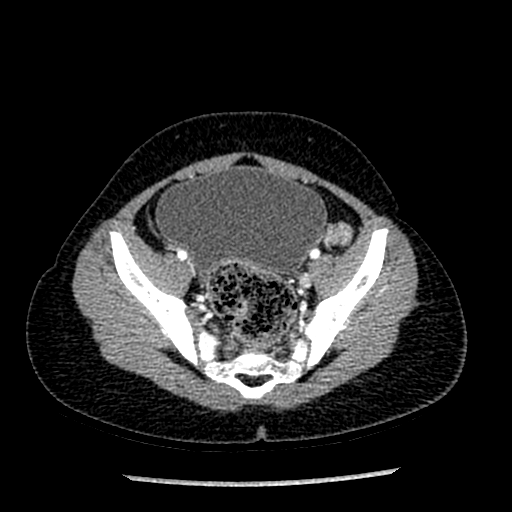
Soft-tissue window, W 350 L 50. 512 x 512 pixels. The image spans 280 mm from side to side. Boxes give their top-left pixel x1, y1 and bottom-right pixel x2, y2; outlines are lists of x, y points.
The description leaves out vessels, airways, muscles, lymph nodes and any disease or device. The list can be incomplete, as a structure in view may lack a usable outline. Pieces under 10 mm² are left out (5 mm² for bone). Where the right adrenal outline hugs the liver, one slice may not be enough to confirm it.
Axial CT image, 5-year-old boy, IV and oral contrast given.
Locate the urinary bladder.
Outline [237, 166, 274, 172, 303, 184, 322, 199, 326, 210, 325, 228, 295, 270, 279, 273, 244, 259, 230, 259, 208, 271, 201, 271, 192, 264, 180, 245, 161, 233, 156, 213, 166, 189, 214, 170].
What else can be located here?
Large intestine: x1=206 y1=262 x2=263 y2=328; x1=325 y1=222 x2=352 y2=246
Rectum: outline [266, 272, 283, 278, 294, 289, 297, 297, 295, 314, 289, 328, 279, 340, 266, 346, 249, 345, 241, 341, 232, 330]
Bones: outline [111, 232, 117, 232, 121, 235, 134, 262, 154, 287, 165, 294, 176, 297, 185, 305, 183, 312, 192, 329, 193, 348, 197, 356, 196, 364, 185, 357, 167, 337, 167, 334, 162, 332, 159, 322, 121, 280, 113, 257]; x1=198 y1=332 x2=215 y2=360; outline [250, 353, 256, 355, 264, 354, 277, 361, 282, 360, 288, 363, 293, 361, 300, 366, 299, 375, 287, 383, 280, 382, 275, 384, 260, 397, 245, 397, 233, 386, 225, 382, 219, 382, 206, 373, 205, 368, 208, 363, 215, 362, 221, 365, 233, 365, 237, 358] with a hole [238, 372, 256, 376, 268, 373, 273, 378, 261, 386, 251, 388, 234, 377]; x1=292 y1=341 x2=307 y2=361; outline [384, 228, 387, 230, 386, 241, 378, 276, 349, 313, 348, 321, 343, 324, 345, 327, 334, 336, 318, 361, 308, 366, 307, 361, 312, 341, 305, 333, 305, 329, 314, 318, 317, 307, 325, 299, 340, 292, 352, 280, 364, 260, 372, 234, 376, 230]
Skin surface: outline [226, 111, 277, 111, 312, 118, 346, 136, 376, 168, 404, 219, 428, 244, 446, 270, 463, 311, 467, 332, 464, 365, 454, 386, 440, 400, 394, 421, 334, 437, 298, 442, 203, 445, 156, 439, 105, 425, 67, 408, 40, 382, 26, 347, 28, 307, 36, 284, 74, 225, 121, 164, 147, 139, 186, 118]